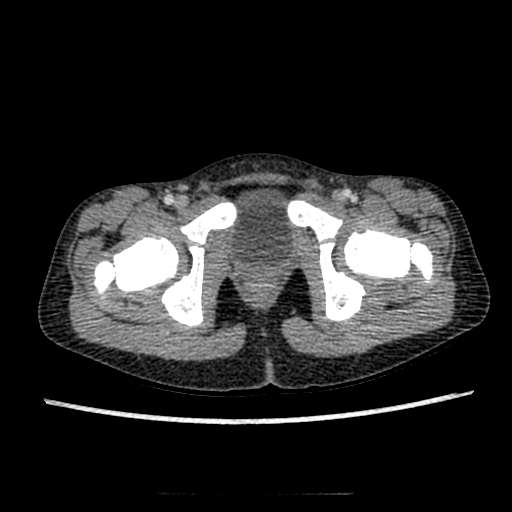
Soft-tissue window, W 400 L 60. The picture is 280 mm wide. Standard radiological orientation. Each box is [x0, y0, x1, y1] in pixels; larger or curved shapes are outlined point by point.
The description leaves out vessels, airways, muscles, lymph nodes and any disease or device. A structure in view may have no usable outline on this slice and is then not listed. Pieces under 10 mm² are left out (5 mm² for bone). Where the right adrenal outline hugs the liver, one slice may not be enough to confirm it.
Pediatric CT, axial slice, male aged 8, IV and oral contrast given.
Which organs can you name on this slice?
Right proximal femur, urinary bladder and left proximal femur.
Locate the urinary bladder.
Outline 255,199 269,200 279,205 286,212 289,220 291,247 288,253 276,263 262,265 249,263 235,256 231,248 230,237 237,209 245,202.
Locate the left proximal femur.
Outline 367,231 405,237 411,243 422,242 431,254 430,277 426,279 412,262 405,273 399,277 377,277 352,270 345,259 346,243 352,234.
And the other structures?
- Right proximal femur: outline 149,238 165,238 174,248 177,264 172,275 138,289 122,288 115,280 104,289 97,289 94,286 94,271 100,264
- Other bones: outline 224,202 229,202 233,206 235,216 232,224 228,227 209,230 205,242 198,245 203,248 204,266 201,291 203,317 197,325 189,326 173,319 161,300 168,288 191,271 193,257 189,248 197,243 180,229 210,208; outline 296,200 304,201 314,207 319,208 332,217 341,220 342,223 333,237 329,237 320,241 312,227 308,225 296,225 290,219 288,213 289,205; outline 329,242 333,242 334,244 330,255 334,269 337,272 343,272 349,278 357,281 365,292 361,297 360,308 353,315 339,321 331,320 327,317 325,311 325,292 319,262 319,246 320,244
- Skin surface: outline 252,153 290,156 347,174 418,178 440,188 461,212 487,281 489,305 482,321 435,349 379,375 341,385 306,389 266,387 242,391 195,391 170,387 127,375 70,352 46,336 38,318 41,290 60,231 82,201 107,188 172,180 217,160